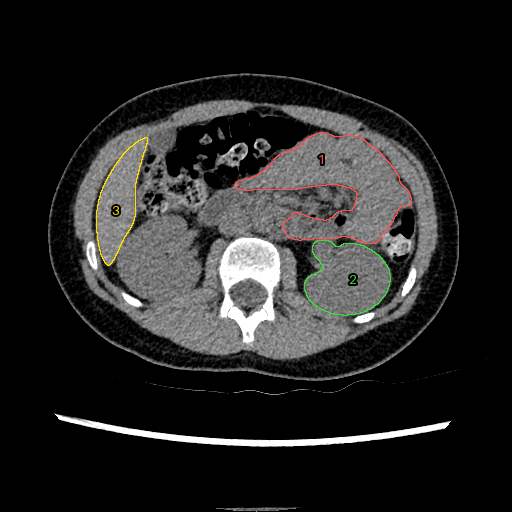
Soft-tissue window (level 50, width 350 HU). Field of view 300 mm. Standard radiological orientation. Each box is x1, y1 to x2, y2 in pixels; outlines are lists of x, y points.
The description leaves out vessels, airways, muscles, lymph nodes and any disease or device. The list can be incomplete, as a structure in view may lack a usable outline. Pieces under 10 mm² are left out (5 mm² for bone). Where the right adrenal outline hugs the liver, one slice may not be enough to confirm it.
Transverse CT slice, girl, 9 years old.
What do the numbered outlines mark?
1: small bowel
2: left kidney
3: liver
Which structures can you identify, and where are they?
- Liver: outline [144, 137, 147, 137, 147, 143, 135, 183, 134, 220, 114, 259, 107, 265, 100, 254, 96, 232, 96, 210, 100, 192, 122, 154]
- Right kidney: outline [164, 215, 179, 216, 186, 221, 189, 251, 200, 263, 201, 269, 197, 281, 188, 291, 174, 298, 158, 300, 133, 292, 122, 279, 117, 260, 123, 243, 137, 227]
- Large bowel: outline [245, 110, 293, 118, 307, 127, 307, 133, 294, 147, 274, 153, 256, 173, 224, 178, 223, 186, 210, 190, 206, 199, 193, 209, 167, 210, 156, 216, 146, 216, 139, 211, 137, 191, 144, 161, 149, 154, 163, 154, 171, 150, 183, 126]; x1=381 y1=207 x2=416 y2=263
- Gallbladder: x1=150 y1=126 x2=175 y2=151
- Duodenum: outline [227, 190, 239, 190, 259, 200, 265, 200, 282, 206, 289, 210, 289, 215, 286, 218, 281, 219, 269, 211, 260, 209, 250, 212, 229, 213, 217, 224, 212, 226, 201, 223, 198, 219, 198, 214, 203, 205, 212, 196]
- Vertebral canal: x1=233 y1=279 x2=264 y2=307
- Small bowel: outline [319, 132, 361, 137, 390, 163, 408, 190, 411, 204, 397, 210, 377, 242, 364, 243, 346, 236, 298, 240, 284, 232, 282, 225, 294, 212, 325, 220, 338, 211, 351, 210, 357, 194, 348, 187, 327, 184, 297, 189, 244, 190, 234, 186, 238, 180, 262, 171, 277, 155, 294, 149]
- Left kidney: outline [317, 240, 328, 240, 336, 246, 343, 243, 360, 244, 378, 254, 390, 274, 389, 286, 381, 300, 366, 311, 347, 315, 330, 313, 314, 305, 306, 295, 304, 282, 322, 267, 312, 252, 312, 245]
- Bone: x1=87 y1=242 x2=97 y2=268; x1=122 y1=293 x2=140 y2=305; outline [240, 238, 257, 238, 270, 243, 279, 258, 279, 278, 271, 291, 273, 319, 262, 320, 254, 329, 253, 339, 249, 342, 243, 340, 241, 328, 234, 319, 221, 315, 221, 307, 226, 294, 220, 276, 221, 260, 229, 245] with a hole [245, 277, 252, 277, 259, 281, 269, 292, 269, 297, 262, 308, 247, 318, 233, 305, 227, 294, 227, 290, 232, 284]; x1=355 y1=313 x2=373 y2=322; x1=402 y1=269 x2=415 y2=295
- Body surface (skin): outline [238, 73, 302, 78, 385, 106, 406, 119, 420, 133, 443, 171, 455, 205, 459, 230, 453, 282, 442, 306, 427, 326, 393, 357, 364, 373, 306, 382, 248, 371, 189, 371, 161, 366, 99, 335, 73, 308, 58, 283, 48, 247, 50, 207, 60, 178, 85, 137, 121, 104, 148, 90, 207, 76]